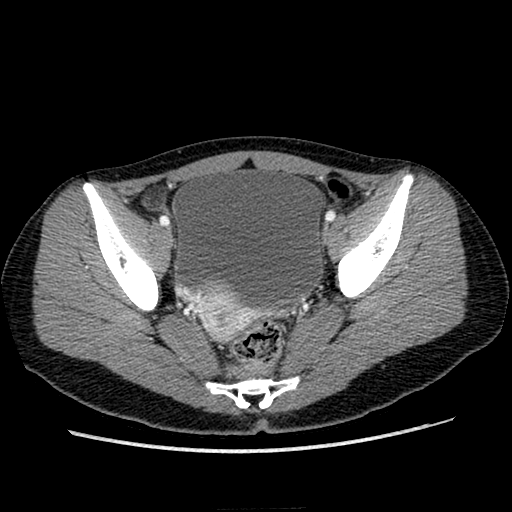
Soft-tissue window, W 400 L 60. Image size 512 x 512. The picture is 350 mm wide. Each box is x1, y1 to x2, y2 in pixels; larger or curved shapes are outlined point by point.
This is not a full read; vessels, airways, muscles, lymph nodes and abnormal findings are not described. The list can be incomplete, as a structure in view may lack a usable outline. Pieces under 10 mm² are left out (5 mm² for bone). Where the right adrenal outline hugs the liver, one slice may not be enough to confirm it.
Transverse CT slice, girl aged 15, with intravenous contrast.
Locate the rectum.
Outline [261, 315, 270, 316, 278, 323, 280, 329, 281, 354, 273, 371, 267, 376, 226, 376, 223, 369, 224, 365, 235, 361, 235, 357, 230, 349, 232, 342, 245, 332, 254, 320].
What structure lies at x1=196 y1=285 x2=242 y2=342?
Uterus with cervix.
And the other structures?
Large bowel: x1=325 y1=177 x2=351 y2=201
Bladder: outline [241, 170, 292, 174, 313, 185, 321, 196, 321, 278, 311, 291, 283, 306, 261, 308, 244, 304, 227, 287, 218, 283, 192, 291, 184, 287, 176, 276, 179, 237, 174, 197, 177, 191, 201, 176]
Bone: outline [86, 183, 94, 187, 122, 236, 152, 269, 158, 287, 157, 302, 152, 309, 144, 310, 138, 307, 126, 295, 106, 264, 99, 248, 90, 203, 83, 189]; outline [296, 377, 298, 378, 298, 381, 295, 388, 286, 390, 277, 395, 265, 408, 261, 408, 259, 406, 259, 403, 265, 396, 264, 392, 243, 393, 241, 395, 249, 405, 246, 408, 241, 408, 237, 406, 234, 400, 229, 396, 224, 393, 213, 394, 206, 386, 208, 382, 231, 385, 252, 379, 270, 379, 272, 381, 278, 381]; outline [406, 175, 412, 177, 412, 182, 408, 190, 398, 244, 383, 269, 369, 286, 356, 296, 348, 297, 339, 286, 339, 262, 347, 252, 373, 231]
Body surface (skin): outline [232, 136, 283, 136, 310, 140, 369, 156, 408, 160, 443, 177, 483, 222, 510, 279, 510, 296, 495, 337, 428, 387, 348, 425, 303, 435, 259, 435, 248, 439, 178, 437, 95, 413, 52, 388, 24, 362, 1, 296, 1, 268, 26, 222, 58, 186, 73, 176, 131, 164, 187, 144]